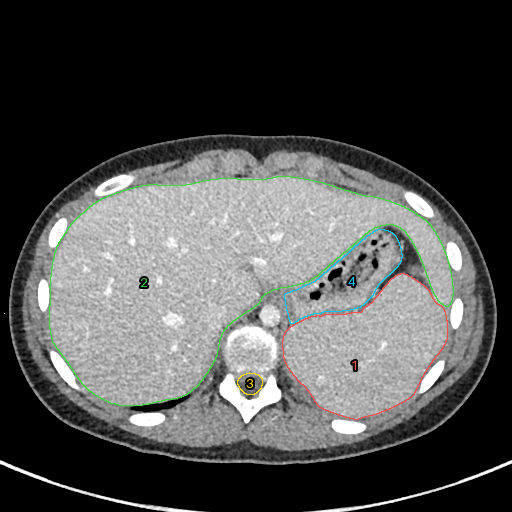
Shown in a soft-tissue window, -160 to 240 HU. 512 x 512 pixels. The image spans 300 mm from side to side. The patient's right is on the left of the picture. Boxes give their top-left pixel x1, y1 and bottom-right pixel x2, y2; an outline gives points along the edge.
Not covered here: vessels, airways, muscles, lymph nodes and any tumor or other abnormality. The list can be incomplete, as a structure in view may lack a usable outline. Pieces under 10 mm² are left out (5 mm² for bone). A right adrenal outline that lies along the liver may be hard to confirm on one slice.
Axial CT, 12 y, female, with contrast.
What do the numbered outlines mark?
1: spleen
2: liver
3: spinal canal
4: stomach
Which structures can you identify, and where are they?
Liver: outline [276, 176, 314, 180, 389, 200, 425, 219, 447, 256, 453, 286, 451, 303, 445, 306, 437, 300, 420, 257, 406, 233, 392, 224, 381, 225, 366, 233, 311, 280, 266, 293, 257, 305, 228, 325, 221, 335, 211, 367, 187, 394, 142, 405, 118, 405, 89, 391, 52, 342, 49, 328, 52, 261, 56, 246, 70, 224, 101, 198, 136, 186]; 176.0 cm²
Right lung: x1=146 y1=403 x2=172 y2=408
Spinal canal: x1=237 y1=372 x2=262 y2=394
Spleen: outline [400, 273, 423, 284, 443, 307, 447, 339, 442, 349, 424, 373, 414, 394, 389, 409, 353, 419, 319, 407, 284, 361, 282, 339, 285, 331, 310, 316, 360, 312, 391, 278]; 53.2 cm²
Stomach: outline [377, 229, 388, 230, 396, 236, 402, 257, 398, 266, 378, 285, 373, 295, 360, 307, 314, 313, 290, 323, 284, 294, 317, 279]; 18.5 cm²
Bones: x1=38 y1=280 x2=49 y2=310; outline [62, 218, 67, 223, 65, 230, 57, 243, 54, 246, 51, 246, 48, 241, 50, 231, 57, 221]; outline [52, 352, 55, 352, 59, 355, 73, 374, 76, 385, 75, 387, 70, 385, 60, 375, 54, 366, 50, 355]; x1=96 y1=176 x2=131 y2=195; x1=131 y1=413 x2=163 y2=425; outline [228, 375, 231, 375, 233, 377, 240, 394, 246, 399, 252, 399, 257, 397, 270, 377, 274, 378, 277, 388, 280, 392, 280, 396, 276, 401, 260, 408, 248, 421, 245, 421, 239, 410, 220, 392, 220, 385]; outline [246, 326, 260, 328, 274, 339, 275, 355, 273, 357, 270, 353, 270, 348, 263, 344, 257, 343, 244, 345, 247, 340, 242, 335, 237, 336, 229, 344, 228, 343, 228, 338, 231, 333]; x1=332 y1=420 x2=364 y2=433; outline [409, 192, 421, 198, 430, 207, 432, 211, 431, 216, 425, 216, 419, 213, 409, 204, 405, 197, 405, 195]; outline [439, 361, 443, 363, 443, 368, 440, 374, 427, 389, 421, 391, 420, 386, 422, 380, 430, 369]; x1=446 y1=242 x2=461 y2=269; x1=450 y1=299 x2=463 y2=327
Skin surface: outline [212, 134, 313, 136, 358, 146, 396, 162, 422, 178, 460, 215, 472, 233, 489, 272, 495, 295, 496, 331, 491, 355, 480, 380, 461, 406, 442, 424, 396, 447, 330, 463, 199, 463, 143, 453, 94, 437, 63, 422, 37, 397, 16, 358, 8, 319, 12, 276, 33, 224, 66, 186, 98, 164, 142, 146]